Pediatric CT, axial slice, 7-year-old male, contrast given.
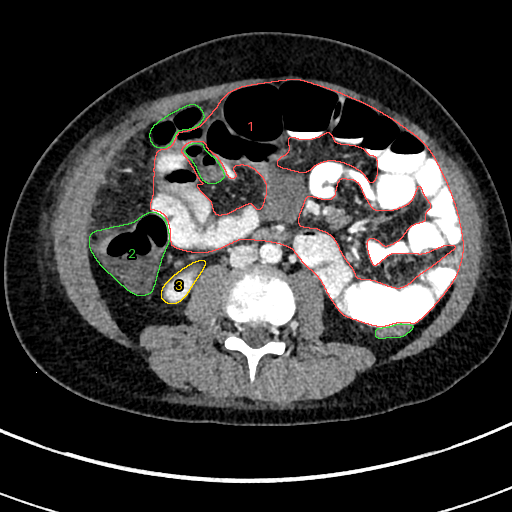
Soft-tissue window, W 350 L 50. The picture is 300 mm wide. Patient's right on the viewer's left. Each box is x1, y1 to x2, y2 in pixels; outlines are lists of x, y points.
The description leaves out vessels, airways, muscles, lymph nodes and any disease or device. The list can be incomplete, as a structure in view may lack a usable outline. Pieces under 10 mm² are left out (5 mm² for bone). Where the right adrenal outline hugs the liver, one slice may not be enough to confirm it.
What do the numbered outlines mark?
1: small bowel
2: large bowel
3: right kidney
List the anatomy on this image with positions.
Small bowel: outline [286, 79, 311, 82, 375, 108, 416, 135, 439, 165, 459, 217, 463, 252, 452, 283, 417, 322, 376, 326, 343, 315, 318, 277, 291, 248, 279, 243, 239, 239, 208, 252, 176, 248, 171, 245, 166, 217, 150, 209, 154, 159, 158, 150, 169, 147, 178, 132, 199, 126, 228, 92, 241, 86] with a hole [327, 132, 335, 142, 360, 147, 376, 158, 377, 174, 372, 182, 355, 167, 335, 160, 320, 162, 305, 172, 277, 164, 289, 150, 290, 137, 312, 139] with a hole [191, 141, 202, 141, 230, 178, 236, 176, 233, 169, 236, 165, 253, 168, 266, 184, 262, 206, 257, 209, 248, 203, 226, 214, 216, 214, 211, 201, 197, 186, 203, 183, 181, 151] with a hole [342, 178, 357, 182, 375, 210, 393, 210, 408, 204, 418, 186, 430, 204, 425, 219, 411, 225, 392, 244, 385, 246, 374, 238, 367, 240, 373, 265, 392, 253, 421, 254, 444, 245, 455, 247, 399, 288, 358, 278, 330, 234, 301, 226, 298, 222, 305, 199, 308, 196, 331, 199]
Large bowel: outline [148, 212, 156, 212, 164, 218, 169, 241, 152, 291, 145, 295, 136, 295, 99, 264, 90, 250, 89, 236, 96, 230, 133, 222]; outline [189, 104, 195, 104, 200, 107, 204, 115, 201, 122, 195, 127, 179, 130, 175, 134, 170, 144, 166, 147, 154, 146, 149, 137, 149, 133, 153, 125, 168, 114]; outline [192, 143, 203, 144, 204, 148, 217, 160, 224, 173, 224, 177, 220, 181, 216, 183, 207, 183, 202, 180, 196, 167, 184, 152, 184, 149, 189, 144]; x1=375 y1=323 x2=413 y2=338
Right kidney: outline [198, 260, 204, 260, 205, 265, 187, 294, 176, 303, 165, 302, 161, 298, 161, 290, 164, 284, 182, 268]
Bone: outline [231, 336, 239, 338, 248, 346, 254, 349, 260, 348, 269, 342, 281, 342, 284, 345, 284, 349, 281, 353, 264, 354, 258, 360, 252, 377, 250, 375, 250, 369, 246, 356, 237, 349, 229, 349, 226, 347, 225, 342]; outline [246, 276, 258, 276, 267, 282, 272, 279, 284, 282, 293, 297, 294, 310, 291, 317, 278, 325, 259, 318, 247, 321, 233, 319, 228, 313, 228, 307, 234, 302, 232, 292, 236, 285]
Body surface (skin): outline [245, 32, 321, 36, 363, 48, 384, 58, 414, 78, 438, 100, 468, 137, 487, 168, 510, 221, 510, 325, 479, 366, 439, 395, 422, 403, 349, 421, 307, 425, 178, 423, 105, 407, 69, 391, 47, 376, 18, 340, 1, 292, 1, 253, 16, 202, 41, 155, 81, 111, 125, 78, 190, 46]